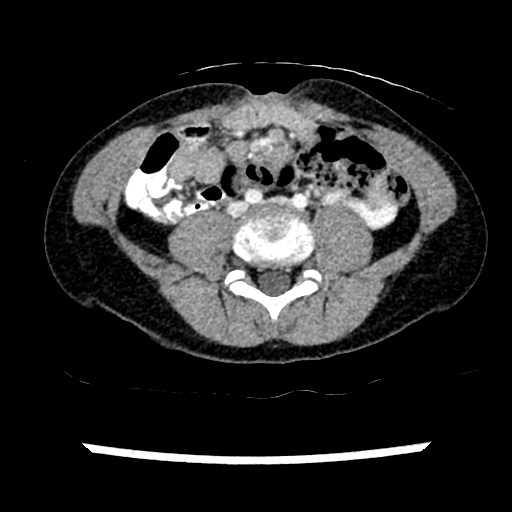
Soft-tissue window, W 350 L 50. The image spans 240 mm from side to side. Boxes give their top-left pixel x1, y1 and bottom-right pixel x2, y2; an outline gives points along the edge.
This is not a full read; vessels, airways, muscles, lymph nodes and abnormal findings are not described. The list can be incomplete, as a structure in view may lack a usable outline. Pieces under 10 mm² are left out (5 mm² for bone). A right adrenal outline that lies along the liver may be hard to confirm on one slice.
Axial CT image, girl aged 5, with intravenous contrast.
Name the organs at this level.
Small bowel and large bowel.
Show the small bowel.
Outline [250, 102, 278, 102, 317, 122, 309, 138, 290, 160, 281, 163, 255, 159, 225, 161, 217, 180, 226, 201, 194, 211, 171, 226, 154, 222, 126, 204, 123, 198, 126, 182, 143, 150, 159, 131, 219, 118]; outline [377, 177, 383, 180, 388, 199, 398, 208, 398, 214, 395, 220, 381, 229, 375, 231, 369, 228, 357, 213, 341, 201, 335, 201, 327, 206, 324, 206, 321, 203, 321, 198, 324, 193, 345, 193, 352, 194, 358, 198, 365, 198, 368, 195, 372, 180].
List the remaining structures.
Large bowel: outline [319, 123, 340, 126, 375, 145, 408, 181, 411, 190, 409, 201, 403, 206, 394, 203, 380, 175, 369, 181, 365, 192, 359, 189, 327, 191, 320, 189, 311, 179, 300, 177, 288, 188, 251, 188, 232, 199, 224, 193, 219, 175, 225, 163, 289, 163, 311, 138]
Bone: outline [235, 270, 242, 272, 242, 280, 245, 283, 271, 297, 279, 296, 302, 283, 306, 279, 305, 273, 308, 270, 314, 270, 317, 272, 319, 274, 319, 279, 316, 282, 317, 286, 314, 291, 292, 299, 280, 310, 275, 317, 272, 317, 267, 308, 260, 302, 232, 291, 226, 281, 226, 278]; x1=234 y1=220 x2=311 y2=259
Body surface (skin): outline [312, 77, 342, 80, 369, 93, 441, 146, 467, 177, 484, 215, 487, 245, 475, 282, 457, 303, 380, 342, 355, 351, 291, 363, 238, 364, 207, 360, 160, 346, 125, 323, 74, 300, 60, 287, 46, 256, 46, 212, 65, 166, 93, 136, 140, 104, 183, 86, 227, 82, 269, 92]